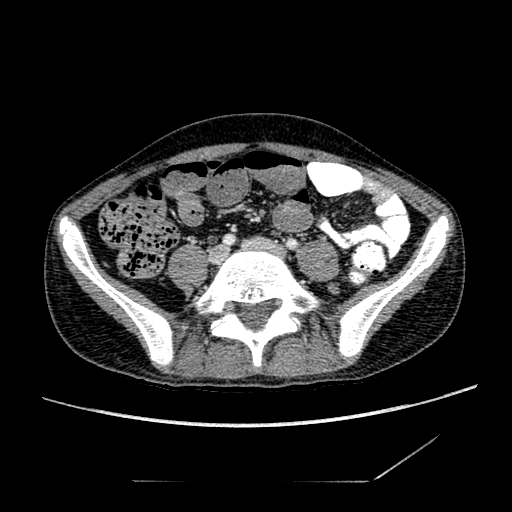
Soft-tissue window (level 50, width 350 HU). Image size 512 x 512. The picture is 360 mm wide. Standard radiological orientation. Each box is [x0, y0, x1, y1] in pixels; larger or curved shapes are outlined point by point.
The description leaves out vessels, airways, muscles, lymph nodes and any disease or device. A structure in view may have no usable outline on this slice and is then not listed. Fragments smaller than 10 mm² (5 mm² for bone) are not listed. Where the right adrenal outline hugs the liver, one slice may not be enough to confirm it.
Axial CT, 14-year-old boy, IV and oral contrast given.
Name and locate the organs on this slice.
Small bowel: outline 251,149 302,160 346,164 377,180 394,191 403,202 410,221 405,241 390,257 384,245 375,239 365,239 344,249 317,227 300,232 280,230 274,226 271,213 282,199 252,177 248,179 249,187 244,198 229,207 212,204 202,186 194,195 203,204 203,219 196,227 184,224 176,203 160,184 163,170 172,164 212,160; area 71.8 cm². Large bowel: outline 144,181 155,183 163,192 167,201 166,218 177,226 180,238 165,254 164,266 156,276 127,277 116,266 118,250 108,246 100,237 97,218 108,200 127,196 134,184; [348, 241, 386, 286]; area 33.9 cm². Bone: outline 64,217 77,228 89,258 100,276 113,288 132,301 160,315 167,322 171,332 172,349 171,358 168,362 159,363 151,358 148,345 135,322 112,297 72,261 63,246 64,235 59,229 60,222; outline 248,251 265,252 279,258 295,281 315,300 313,307 308,304 305,313 292,311 288,314 299,322 297,328 269,339 262,348 258,366 254,364 250,348 243,341 215,335 211,325 231,314 246,330 260,332 272,314 281,307 282,300 274,297 251,305 227,300 220,311 209,314 197,303 226,260 234,254; outline 441,216 447,219 448,228 445,232 444,244 434,260 383,306 365,333 359,350 352,355 343,354 340,351 341,319 352,307 397,281 410,268 430,228. The body surface (skin) is at outline 252,112 291,114 327,124 426,184 451,205 463,236 465,277 461,300 448,328 428,348 393,369 354,381 328,381 304,386 169,387 124,377 79,357 58,333 46,300 44,252 48,228 57,209 85,185 178,128 216,116.